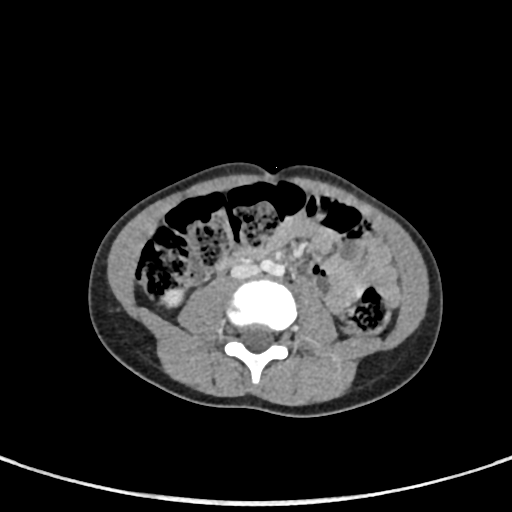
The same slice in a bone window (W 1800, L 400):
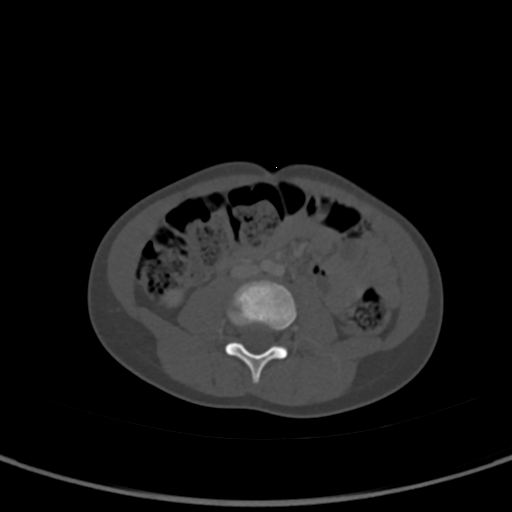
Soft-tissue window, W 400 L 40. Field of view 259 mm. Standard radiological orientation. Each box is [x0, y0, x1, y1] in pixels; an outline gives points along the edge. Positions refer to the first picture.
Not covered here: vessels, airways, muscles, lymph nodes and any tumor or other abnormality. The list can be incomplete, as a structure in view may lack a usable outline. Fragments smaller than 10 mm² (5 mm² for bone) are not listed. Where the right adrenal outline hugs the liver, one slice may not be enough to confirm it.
Transverse CT slice, girl, 5 years old, contrast given.
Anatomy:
Large intestine: outline 262,179 286,179 299,184 307,195 302,209 278,227 266,247 235,247 207,281 190,288 168,289 161,296 159,305 150,301 134,280 134,268 142,245 163,215 189,196; outline 370,285 378,291 389,309 389,321 385,330 379,334 373,335 343,335 336,324 338,315 358,296 363,288. Right kidney at [162, 289, 184, 307]. Small intestine at outline 309,192 336,196 357,206 380,229 399,272 397,286 401,301 395,309 390,307 380,290 369,283 339,312 332,314 307,274 311,255 306,250 309,240 306,236 295,237 256,259 239,255 229,269 220,271 235,249 267,249 281,226 305,208. Bones at outline 230,342 238,342 248,351 254,354 264,352 272,346 282,346 285,348 287,354 281,359 272,359 267,362 261,370 259,379 255,382 252,379 252,375 248,366 238,357 230,355 226,352 225,347; outline 261,280 267,280 283,286 293,299 295,317 289,325 282,329 274,329 258,322 237,324 230,318 230,313 236,309 234,295 238,289 249,282. The skin surface is at outline 233,162 252,164 268,171 294,166 328,170 392,208 421,235 439,272 441,322 429,357 405,384 380,399 350,410 314,417 292,417 188,401 142,379 106,349 92,324 88,287 94,257 107,232 124,213 151,194 204,169.